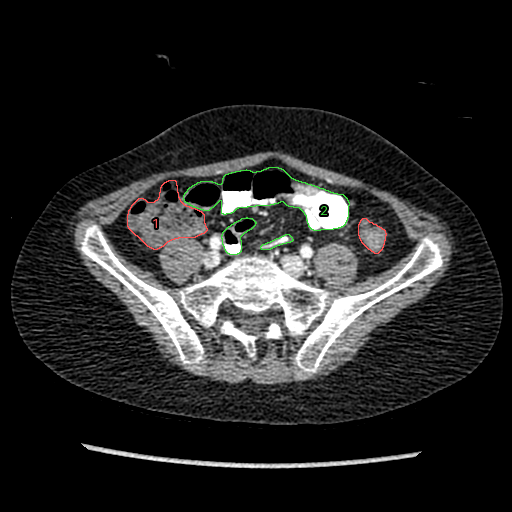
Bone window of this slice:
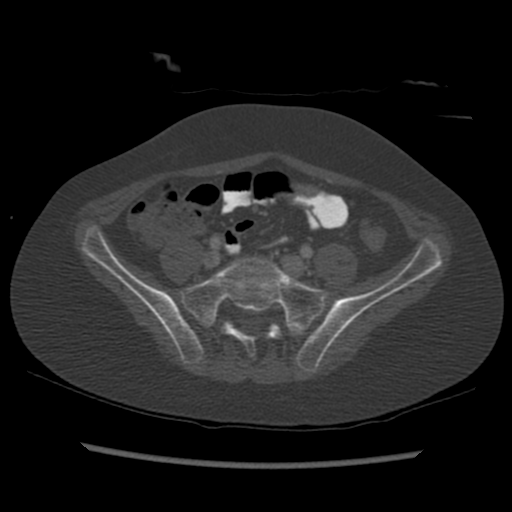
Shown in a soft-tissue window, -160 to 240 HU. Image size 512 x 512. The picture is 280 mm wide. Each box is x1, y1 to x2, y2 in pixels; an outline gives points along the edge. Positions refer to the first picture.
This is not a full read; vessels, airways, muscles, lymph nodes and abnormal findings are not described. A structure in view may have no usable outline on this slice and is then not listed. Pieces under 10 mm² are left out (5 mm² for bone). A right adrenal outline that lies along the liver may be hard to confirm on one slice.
Axial CT, 10 y, boy, with intravenous contrast.
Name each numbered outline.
1: large intestine
2: small intestine
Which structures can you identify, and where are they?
| Structure | Location |
|---|---|
| Small intestine | outline [268, 167, 281, 168, 296, 180, 343, 194, 349, 202, 345, 224, 333, 229, 313, 230, 298, 207, 288, 206, 282, 201, 270, 205, 239, 207, 231, 213, 223, 214, 220, 200, 209, 210, 203, 210, 183, 199, 187, 189, 197, 182, 212, 181, 220, 184, 225, 174, 246, 169, 255, 172]; outline [246, 217, 252, 218, 256, 223, 251, 229, 245, 232, 240, 237, 241, 251, 237, 254, 229, 254, 225, 251, 222, 244, 222, 232, 234, 222]; x1=260 y1=234 x2=293 y2=249 |
| Large intestine | outline [168, 180, 176, 181, 178, 196, 185, 205, 204, 214, 207, 230, 195, 237, 172, 239, 163, 246, 153, 249, 128, 228, 127, 214, 131, 205, 138, 198, 143, 198, 148, 202, 156, 200, 161, 185]; outline [362, 218, 366, 218, 370, 222, 376, 224, 385, 230, 386, 235, 384, 244, 382, 249, 378, 253, 374, 253, 368, 249, 359, 238, 358, 224] |
| Bones | outline [92, 224, 99, 228, 111, 252, 127, 270, 144, 283, 164, 291, 172, 298, 180, 315, 194, 332, 203, 349, 200, 359, 194, 363, 184, 363, 174, 342, 153, 312, 112, 273, 82, 250, 82, 237, 85, 229]; outline [239, 258, 268, 260, 273, 268, 288, 276, 296, 286, 304, 284, 324, 290, 327, 294, 322, 311, 298, 333, 286, 325, 284, 309, 278, 302, 255, 311, 239, 307, 227, 296, 218, 304, 213, 322, 206, 327, 194, 311, 186, 308, 181, 292, 191, 284, 199, 284, 211, 278]; x1=223 y1=322 x2=254 y2=346; x1=267 y1=323 x2=280 y2=338; outline [425, 237, 428, 237, 438, 248, 441, 264, 419, 279, 375, 302, 358, 315, 327, 348, 318, 363, 317, 371, 307, 373, 297, 368, 294, 359, 308, 337, 322, 323, 334, 300, 370, 292, 389, 281, 405, 267, 407, 258, 418, 249, 422, 238] |
| Skin surface | outline [238, 104, 308, 107, 350, 118, 397, 146, 469, 207, 495, 260, 502, 292, 497, 336, 475, 369, 458, 382, 421, 401, 378, 416, 327, 425, 263, 425, 182, 417, 120, 403, 62, 379, 31, 352, 17, 329, 12, 312, 12, 275, 30, 229, 56, 192, 78, 174, 143, 143, 189, 116] |